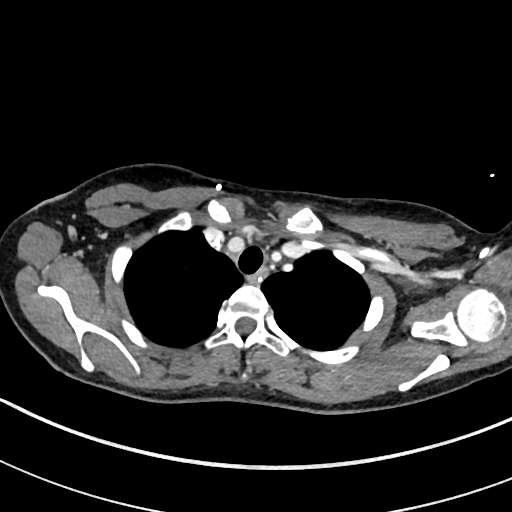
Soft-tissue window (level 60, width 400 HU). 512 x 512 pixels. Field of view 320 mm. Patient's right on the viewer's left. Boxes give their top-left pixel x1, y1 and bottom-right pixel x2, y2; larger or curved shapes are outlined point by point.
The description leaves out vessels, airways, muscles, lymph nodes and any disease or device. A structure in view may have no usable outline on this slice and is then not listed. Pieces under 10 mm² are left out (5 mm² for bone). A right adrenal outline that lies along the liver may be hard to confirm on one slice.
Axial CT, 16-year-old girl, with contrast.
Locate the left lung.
Outline [317, 251, 328, 252, 356, 272, 369, 294, 369, 304, 359, 324, 331, 349, 313, 349, 294, 340, 276, 321, 274, 310, 262, 290, 262, 283, 268, 277, 278, 272, 291, 272, 297, 260].
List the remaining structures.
Right lung: outline [193, 228, 201, 231, 209, 247, 232, 262, 243, 280, 221, 302, 215, 326, 208, 335, 180, 347, 165, 345, 151, 339, 137, 325, 124, 291, 126, 268, 134, 254, 157, 236, 171, 231, 187, 232]
Spinal canal: outline [242, 316, 251, 317, 256, 322, 254, 330, 249, 334, 240, 334, 236, 331, 235, 323, 237, 319]
Esophagus: outline [264, 266, 269, 269, 269, 273, 260, 282, 250, 284, 246, 281, 246, 275, 252, 275]
Bones: outline [42, 285, 57, 286, 63, 289, 68, 295, 74, 314, 78, 318, 88, 323, 91, 323, 116, 337, 133, 358, 139, 368, 139, 371, 138, 372, 136, 370, 123, 352, 111, 340, 98, 333, 87, 330, 82, 334, 81, 340, 79, 342, 76, 333, 68, 321, 60, 303, 52, 297, 42, 296, 38, 293, 37, 289]; x1=81 y1=351 x2=93 y2=370; outline [120, 247, 129, 248, 131, 250, 131, 255, 123, 269, 121, 277, 118, 281, 116, 281, 112, 273, 112, 260, 115, 252]; outline [123, 320, 130, 323, 139, 332, 142, 340, 145, 343, 144, 347, 134, 343, 130, 339, 123, 327]; outline [185, 212, 189, 215, 191, 224, 187, 229, 167, 228, 161, 231, 159, 230, 164, 224, 175, 218, 179, 214]; outline [244, 286, 257, 287, 267, 303, 267, 311, 263, 315, 265, 330, 272, 336, 279, 337, 268, 325, 266, 317, 271, 315, 277, 326, 297, 345, 292, 349, 289, 348, 285, 355, 271, 351, 265, 344, 258, 342, 240, 347, 231, 342, 221, 343, 212, 347, 206, 345, 206, 342, 211, 337, 226, 326, 225, 323, 221, 326, 217, 324, 220, 311, 226, 310, 229, 306, 228, 300, 237, 290] with a hole [236, 302, 257, 308, 259, 311, 257, 313, 232, 311, 229, 307] with a hole [243, 315, 248, 315, 257, 321, 255, 330, 245, 343, 242, 342, 234, 329, 235, 321]; outline [212, 200, 216, 201, 226, 209, 230, 219, 229, 221, 219, 222, 210, 215, 208, 211, 208, 206]; outline [306, 207, 319, 220, 321, 224, 321, 229, 316, 230, 313, 233, 300, 233, 288, 229, 286, 227, 288, 224, 288, 219]; outline [351, 346, 357, 347, 357, 351, 355, 354, 348, 360, 338, 364, 320, 361, 310, 354, 311, 352, 328, 352]; outline [335, 252, 342, 252, 348, 254, 350, 257, 354, 258, 361, 263, 364, 267, 364, 270, 360, 273, 339, 259, 335, 255]; outline [375, 297, 380, 297, 382, 300, 382, 315, 379, 321, 371, 329, 366, 331, 364, 329, 364, 323, 371, 302]; outline [440, 354, 444, 355, 449, 360, 449, 365, 445, 369, 420, 379, 405, 390, 401, 390, 399, 388, 400, 384, 412, 380, 423, 372]; outline [448, 312, 451, 312, 455, 325, 464, 337, 466, 341, 465, 345, 456, 345, 443, 339, 430, 339, 412, 335, 411, 331, 415, 322, 437, 321, 442, 319]; outline [479, 289, 484, 289, 494, 295, 501, 303, 504, 310, 504, 314, 499, 310, 494, 314, 496, 323, 493, 326, 491, 337, 486, 341, 479, 341, 470, 337, 460, 327, 457, 315, 461, 301, 468, 294]
Skin surface: outline [148, 162, 172, 164, 214, 178, 270, 190, 416, 202, 446, 212, 483, 231, 493, 231, 510, 223, 510, 372, 424, 403, 348, 415, 320, 415, 229, 400, 152, 403, 111, 393, 61, 373, 30, 344, 1, 306, 1, 231, 33, 206, 93, 176, 121, 166]